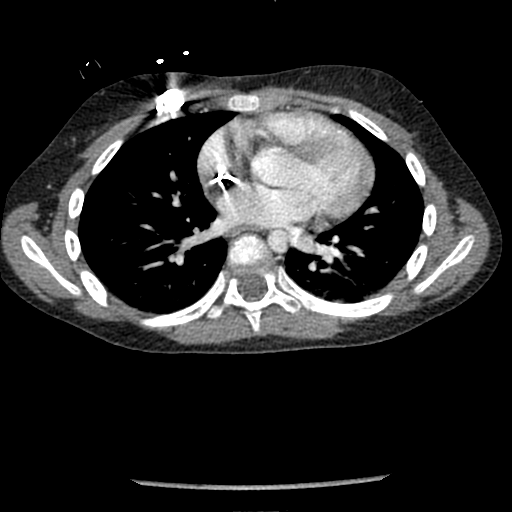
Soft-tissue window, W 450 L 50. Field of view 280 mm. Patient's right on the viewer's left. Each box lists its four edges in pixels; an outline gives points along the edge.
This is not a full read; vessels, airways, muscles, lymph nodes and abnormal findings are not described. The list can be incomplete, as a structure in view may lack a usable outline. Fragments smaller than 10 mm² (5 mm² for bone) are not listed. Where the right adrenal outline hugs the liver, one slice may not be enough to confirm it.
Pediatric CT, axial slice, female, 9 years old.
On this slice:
| Structure | Location |
|---|---|
| Right lung | outline (209, 112) (232, 114) (203, 140) (195, 158) (195, 173) (201, 193) (215, 215) (206, 227) (194, 225) (188, 235) (163, 237) (143, 248) (142, 253) (169, 244) (172, 251) (166, 250) (163, 258) (142, 263) (136, 268) (143, 272) (166, 264) (181, 268) (194, 247) (213, 240) (225, 243) (225, 256) (214, 279) (198, 297) (172, 293) (165, 302) (165, 310) (159, 311) (152, 305) (144, 307) (141, 293) (134, 300) (126, 298) (105, 282) (86, 259) (79, 234) (84, 201) (96, 179) (127, 142) (171, 120) with a hole (172, 168) (180, 178) (175, 184) (167, 175) with a hole (176, 189) (186, 194) (181, 197) (183, 208) (173, 208) (169, 203) (169, 194) with a hole (151, 190) (158, 191) (164, 199) (153, 198) (149, 193) with a hole (138, 223) (151, 224) (162, 236) (139, 228); 52.9 cm² |
| Heart | outline (273, 109) (297, 109) (325, 116) (354, 134) (369, 153) (374, 170) (369, 192) (338, 223) (314, 231) (293, 231) (230, 218) (216, 210) (208, 200) (198, 165) (207, 140) (236, 118); 50.8 cm² |
| Esophagus | left=225, top=224, right=258, bottom=236 |
| Spinal canal | left=239, top=274, right=264, bottom=297 |
| Left lung | left=286, top=253, right=309, bottom=276; outline (343, 119) (358, 124) (396, 153) (421, 197) (423, 212) (417, 240) (409, 256) (392, 275) (386, 277) (367, 276) (351, 263) (348, 260) (351, 258) (369, 262) (369, 256) (373, 253) (331, 232) (360, 211) (362, 216) (383, 213) (378, 203) (364, 208) (374, 190) (376, 161) (368, 143) (345, 125) with a hole (372, 222) (377, 226) (372, 230) (365, 232) (361, 228); 20.7 cm² |
| Bones | outline (23, 236) (30, 238) (41, 250) (53, 268) (64, 279) (78, 288) (78, 294) (72, 293) (63, 286) (47, 268) (27, 256) (22, 248) (21, 240); left=64, top=230, right=80, bottom=260; left=68, top=189, right=83, bottom=218; outline (83, 271) (87, 271) (92, 274) (102, 285) (106, 292) (105, 305) (98, 303) (86, 289) (81, 279) (81, 272); outline (118, 140) (120, 140) (121, 142) (111, 158) (98, 172) (93, 173) (92, 170) (98, 158) (111, 144); outline (220, 273) (222, 273) (224, 279) (222, 290) (210, 306) (196, 318) (191, 319) (185, 323) (168, 326) (151, 326) (143, 323) (145, 320) (152, 319) (158, 316) (172, 314) (193, 305) (199, 301) (213, 287); left=209, top=308, right=221, bottom=317; outline (280, 268) (299, 288) (327, 302) (354, 304) (387, 294) (391, 298) (387, 305) (379, 311) (358, 317) (333, 316) (314, 311) (306, 307) (298, 298) (295, 299) (299, 307) (293, 312) (288, 311) (279, 303) (272, 302) (259, 309) (259, 325) (255, 330) (243, 313) (244, 307) (242, 305) (224, 302) (230, 280) (234, 279) (236, 281) (237, 292) (246, 302) (257, 302) (265, 295) (268, 287) (264, 275) (268, 273) (274, 276) (275, 287) (290, 296) (291, 294) (278, 281); left=229, top=96, right=258, bottom=110; left=230, top=236, right=265, bottom=263; outline (350, 110) (361, 114) (374, 123) (383, 132) (386, 138) (382, 139) (364, 127) (350, 115); outline (409, 153) (415, 156) (423, 170) (425, 177) (425, 182) (423, 185) (419, 184) (416, 181) (406, 163) (406, 157); outline (422, 245) (425, 246) (427, 249) (426, 257) (419, 271) (411, 279) (409, 279) (408, 272) (406, 269) (407, 263) (413, 253); outline (467, 236) (471, 236) (473, 241) (471, 247) (465, 256) (458, 262) (448, 266) (428, 286) (423, 290) (417, 292) (415, 288) (429, 277) (455, 249) (457, 245); left=423, top=205, right=436, bottom=235 |
| Skin surface | outline (325, 64) (372, 68) (398, 80) (429, 111) (482, 187) (497, 218) (501, 252) (490, 277) (464, 302) (401, 335) (367, 345) (253, 354) (154, 353) (109, 343) (52, 317) (26, 302) (1, 281) (1, 212) (10, 189) (80, 105) (95, 92) (142, 74) (190, 72) (239, 76) |